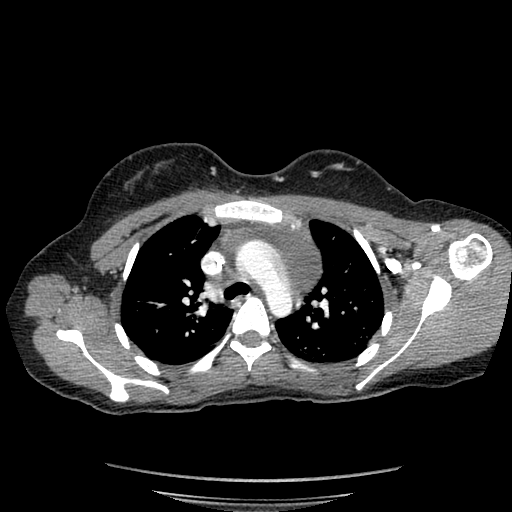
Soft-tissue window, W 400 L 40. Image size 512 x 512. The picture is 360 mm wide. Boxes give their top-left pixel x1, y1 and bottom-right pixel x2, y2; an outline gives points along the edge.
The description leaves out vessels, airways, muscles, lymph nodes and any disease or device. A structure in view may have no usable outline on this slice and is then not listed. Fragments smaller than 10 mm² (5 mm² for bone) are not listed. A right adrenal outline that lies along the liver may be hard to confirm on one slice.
Axial CT image, 16 y, female, with intravenous and oral contrast.
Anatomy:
Right breast: outline [178, 142, 195, 142, 211, 149, 224, 162, 227, 169, 225, 176, 163, 197, 109, 225, 97, 227, 92, 224, 88, 218, 90, 200, 102, 179, 116, 164, 143, 148]
Right lung: outline [185, 216, 196, 216, 209, 228, 218, 229, 199, 259, 203, 275, 201, 289, 197, 293, 188, 278, 181, 279, 188, 288, 181, 303, 193, 307, 185, 316, 197, 323, 218, 306, 229, 310, 231, 317, 222, 335, 208, 345, 205, 353, 182, 363, 168, 363, 150, 356, 126, 332, 122, 323, 122, 297, 141, 248, 157, 232] with a hole [154, 298, 167, 305, 156, 310, 145, 303] with a hole [190, 328, 196, 332, 185, 338, 183, 333]
Esophagus: x1=231 y1=295 x2=248 y2=307
Vertebral canal: x1=240 y1=331 x2=260 y2=347
Left lung: outline [314, 219, 335, 224, 353, 237, 377, 274, 383, 293, 384, 311, 378, 329, 359, 354, 345, 361, 318, 363, 299, 358, 281, 343, 275, 328, 278, 319, 301, 306, 322, 272, 321, 256, 309, 229, 309, 223]
Left breast: outline [326, 149, 342, 151, 362, 161, 404, 194, 411, 202, 410, 208, 399, 214, 339, 197, 295, 191, 285, 185, 282, 172, 288, 165, 308, 152]
Bone: outline [70, 329, 77, 329, 81, 332, 87, 352, 96, 362, 107, 370, 121, 377, 123, 376, 126, 378, 128, 377, 132, 379, 153, 381, 165, 386, 168, 392, 166, 393, 154, 387, 128, 382, 123, 385, 123, 388, 128, 395, 127, 399, 123, 401, 116, 401, 112, 399, 109, 395, 111, 392, 111, 383, 105, 375, 83, 354, 79, 346, 77, 346, 73, 342, 61, 340, 56, 335, 58, 330]; outline [116, 324, 119, 324, 123, 329, 128, 341, 128, 348, 125, 348, 118, 339, 115, 331]; outline [135, 244, 138, 245, 138, 249, 129, 273, 126, 278, 124, 278, 123, 272, 127, 257, 130, 250]; outline [138, 355, 147, 358, 153, 362, 159, 373, 157, 375, 151, 374, 141, 367, 135, 360, 135, 357]; outline [227, 335, 228, 338, 213, 357, 209, 368, 206, 371, 193, 369, 195, 365, 203, 357, 216, 348]; x1=214 y1=200 x2=282 y2=222; outline [233, 340, 237, 340, 243, 346, 246, 347, 257, 347, 262, 342, 265, 341, 271, 346, 271, 349, 264, 352, 255, 359, 249, 370, 247, 368, 245, 360, 238, 352, 230, 347, 230, 343]; x1=232 y1=297 x2=269 y2=336; outline [354, 230, 357, 230, 369, 244, 378, 264, 379, 272, 375, 269, 369, 257, 354, 236]; outline [435, 275, 444, 279, 451, 286, 451, 296, 449, 301, 442, 310, 438, 310, 430, 314, 421, 323, 419, 330, 411, 342, 392, 361, 379, 370, 360, 389, 357, 389, 356, 386, 360, 382, 364, 380, 378, 366, 395, 355, 413, 335, 420, 322, 423, 301, 429, 292, 429, 288]; outline [373, 343, 378, 345, 378, 349, 375, 355, 364, 364, 359, 366, 356, 365, 360, 354]; x1=381 y1=312 x2=392 y2=335; x1=448 y1=233 x2=492 y2=280
Body surface (skin): outline [172, 142, 203, 143, 229, 165, 249, 174, 273, 172, 313, 150, 338, 150, 362, 160, 415, 200, 440, 200, 479, 212, 498, 222, 510, 232, 510, 296, 497, 339, 483, 370, 475, 377, 444, 387, 405, 387, 355, 401, 317, 403, 277, 399, 211, 405, 182, 413, 106, 413, 42, 385, 28, 371, 8, 318, 8, 301, 20, 274, 39, 251, 79, 221, 95, 187, 116, 163, 148, 146]